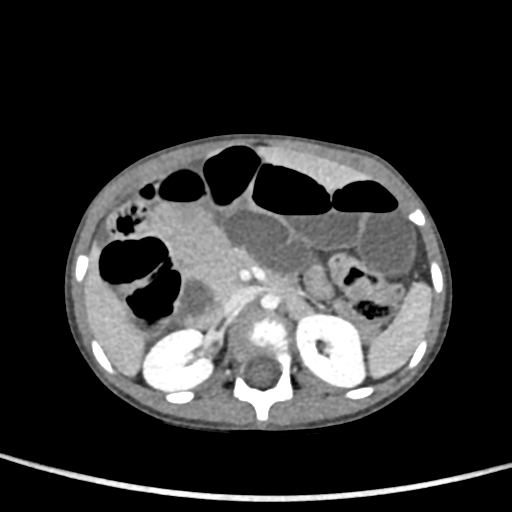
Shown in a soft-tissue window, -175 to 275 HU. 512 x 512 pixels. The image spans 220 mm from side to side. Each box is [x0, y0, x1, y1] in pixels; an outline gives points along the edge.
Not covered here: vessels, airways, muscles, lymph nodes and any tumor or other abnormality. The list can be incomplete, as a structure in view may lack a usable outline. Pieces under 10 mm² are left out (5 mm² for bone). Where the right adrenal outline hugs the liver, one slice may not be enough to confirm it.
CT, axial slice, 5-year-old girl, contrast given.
On this slice:
Spinal canal: [243, 354, 279, 387]. The liver is at outline 92,250 95,251 95,276 98,283 121,308 129,324 143,343 139,367 132,377 124,375 114,366 98,341 88,319 85,284; outline 259,146 281,146 312,154 363,172 366,176 351,179 338,186 332,186 308,171 264,156 258,152 257,148. The spleen is at outline 418,282 425,283 431,290 431,305 424,334 401,366 381,377 372,377 368,365 370,344 375,337 383,334 389,328 408,291. Pancreas: outline 234,247 244,251 258,264 287,283 309,305 314,313 295,320 286,301 268,281 262,268 256,264 247,269 240,269 238,272 239,279 250,285 237,289 225,297 220,295 211,285 208,276 220,257. The duodenum is at [135, 180, 157, 202]; [174, 275, 221, 326]. Small intestine: outline 233,143 247,144 262,157 306,172 332,188 363,178 381,182 398,199 416,232 415,259 409,272 399,277 379,273 368,267 357,250 350,247 317,253 294,279 288,280 242,247 231,245 215,259 205,278 193,273 182,275 172,319 183,327 147,339 133,326 126,310 98,278 97,254 108,236 105,219 130,196 142,204 153,203 159,194 156,181 159,176. The large intestine is at outline 341,252 350,254 388,283 400,282 405,289 393,317 381,325 380,332 373,335 367,345 364,345 359,328 332,309 333,297 316,300 302,283 303,272 312,264 320,264 336,291 335,297 345,299 328,267 328,259. Right kidney at outline 183,329 194,329 201,333 201,345 193,352 197,357 209,360 213,365 213,370 205,381 187,390 174,392 156,389 146,382 142,374 144,358 148,351 163,337. Left kidney: outline 318,314 341,318 356,329 365,368 364,378 357,385 349,388 331,385 316,376 302,361 296,344 298,323. Bones: [76, 256, 87, 279]; [92, 342, 110, 370]; [167, 392, 192, 403]; outline 266,319 279,323 285,332 285,350 289,357 291,395 287,399 273,403 268,410 267,416 264,419 260,419 254,407 249,402 238,398 234,393 234,389 237,380 240,379 250,388 259,391 269,390 277,384 282,374 282,366 278,359 277,350 270,344 260,345 252,339 254,326 258,322; [348, 388, 371, 398]; [410, 211, 424, 224]; [411, 343, 425, 365]; [432, 265, 441, 290]. Skin surface: outline 260,135 297,136 358,148 382,159 399,174 428,210 447,255 452,284 447,329 437,354 419,379 392,402 359,419 277,434 224,433 170,425 143,413 111,391 94,373 78,348 65,304 65,272 70,247 78,225 95,196 110,180 138,160 194,140 241,139.